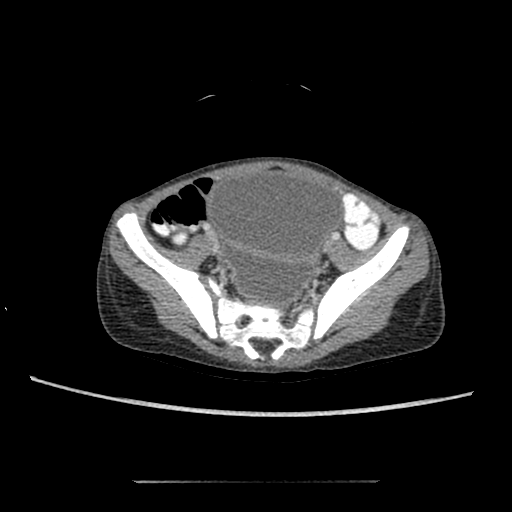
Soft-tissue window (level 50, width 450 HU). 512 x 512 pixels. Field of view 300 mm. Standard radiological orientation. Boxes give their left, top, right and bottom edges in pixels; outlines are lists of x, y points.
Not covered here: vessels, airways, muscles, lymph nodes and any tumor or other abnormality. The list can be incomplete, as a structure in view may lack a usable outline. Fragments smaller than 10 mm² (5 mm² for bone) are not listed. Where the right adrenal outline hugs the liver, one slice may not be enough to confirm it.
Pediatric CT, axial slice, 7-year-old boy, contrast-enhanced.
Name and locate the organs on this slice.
- Large bowel: outline (204, 176) (213, 178) (206, 201) (207, 217) (201, 227) (188, 237) (187, 242) (182, 246) (178, 246) (166, 237) (156, 233) (149, 223) (149, 213) (161, 198) (175, 192) (187, 182); area 9.7 cm²
- Bladder: outline (268, 170) (290, 172) (319, 181) (339, 195) (342, 217) (316, 256) (295, 259) (244, 251) (227, 245) (214, 229) (208, 209) (214, 187) (229, 176); area 32.6 cm²
- Rectum: outline (225, 246) (249, 254) (291, 261) (307, 261) (313, 264) (314, 268) (305, 287) (295, 300) (282, 305) (252, 301) (236, 289) (222, 254); area 12.2 cm²
- Small bowel: outline (344, 191) (359, 198) (374, 209) (381, 217) (381, 225) (377, 240) (368, 249) (359, 251) (353, 248) (344, 235) (345, 206) (341, 194) (341, 192); area 5.8 cm²
- Bone: outline (128, 213) (136, 215) (147, 241) (160, 255) (177, 266) (193, 271) (198, 275) (198, 280) (211, 299) (216, 337) (213, 338) (208, 335) (180, 295) (130, 247) (117, 225) (118, 220); left=209, top=280, right=220, bottom=295; outline (222, 297) (246, 306) (261, 306) (275, 310) (311, 310) (313, 320) (309, 326) (310, 333) (307, 341) (301, 347) (285, 349) (277, 359) (274, 359) (272, 354) (283, 344) (283, 341) (279, 337) (253, 335) (247, 339) (247, 342) (259, 356) (252, 359) (240, 345) (232, 345) (231, 341) (220, 335) (222, 324) (218, 318) (218, 301) with a hole (243, 313) (248, 314) (253, 321) (247, 327) (239, 330) (234, 322) with a hole (279, 316) (296, 316) (299, 319) (293, 328) (286, 330) (277, 321); outline (403, 226) (408, 228) (408, 234) (393, 265) (366, 289) (364, 294) (359, 295) (359, 298) (354, 300) (320, 337) (314, 338) (318, 307) (332, 284) (341, 275) (371, 259) (384, 246) (391, 235)
- Body surface (skin): outline (259, 156) (289, 157) (320, 164) (407, 210) (423, 222) (437, 250) (445, 310) (442, 331) (432, 345) (414, 353) (342, 369) (250, 374) (137, 351) (110, 336) (98, 310) (96, 275) (104, 231) (117, 208) (136, 196) (213, 164)